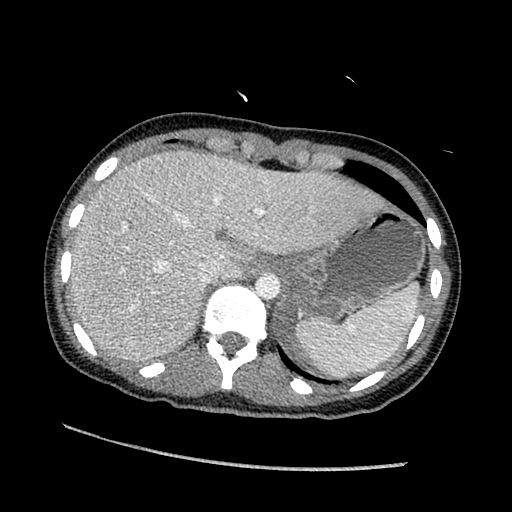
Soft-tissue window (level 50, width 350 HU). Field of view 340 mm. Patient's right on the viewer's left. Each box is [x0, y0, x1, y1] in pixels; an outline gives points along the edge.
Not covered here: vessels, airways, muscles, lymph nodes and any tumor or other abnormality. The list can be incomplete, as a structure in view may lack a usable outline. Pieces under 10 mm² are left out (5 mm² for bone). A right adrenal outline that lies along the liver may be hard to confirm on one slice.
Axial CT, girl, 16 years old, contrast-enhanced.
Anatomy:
Liver: outline 169,150 190,150 218,156 261,170 324,173 368,190 385,205 359,216 324,243 295,253 261,254 240,279 208,284 203,290 193,328 182,345 151,361 127,363 104,351 88,334 78,316 71,287 74,242 89,201 110,176 140,158
Spinal canal: [219, 330, 244, 353]
Spleen: outline 415,280 419,284 419,296 411,326 400,345 385,360 345,376 327,375 308,360 296,336 297,322 321,316 340,325 355,312
Stomach: outline 382,210 401,214 420,230 424,241 420,270 404,284 363,305 344,311 326,309 315,299 300,269 302,263 363,216
Left lung: outline 351,162 360,162 362,164 366,164 368,166 376,168 392,178 405,191 416,206 421,219 418,220 385,195 355,177 347,169 347,165
Bones: [61, 251, 71, 281]; [69, 204, 84, 227]; outline 76,323 82,328 92,342 92,345 96,352 95,355 90,353 78,340 74,331 74,324; outline 110,158 115,158 117,160 116,166 103,179 97,180 95,178 95,173 98,168; [140, 362, 164, 377]; outline 226,286 244,288 261,301 265,309 264,330 266,334 256,342 255,357 234,371 231,377 231,387 228,389 221,386 222,371 210,354 207,344 210,338 215,336 215,340 222,347 220,354 231,360 237,357 236,352 246,346 249,339 233,330 213,334 204,328 209,300 217,290; [290, 378, 311, 394]; outline 377,371 382,371 384,374 374,384 360,390 350,390 353,386 364,378; outline 420,315 424,318 423,327 414,343 410,347 407,347 409,333 418,316; [427, 218, 441, 247]; [430, 269, 442, 297]
Skin surface: outline 176,112 205,112 277,126 357,134 393,148 420,170 438,195 453,226 461,262 461,285 445,343 431,368 411,390 381,409 344,419 249,419 177,409 163,403 135,399 87,377 61,356 46,318 43,281 46,244 60,203 86,165 118,135 149,118